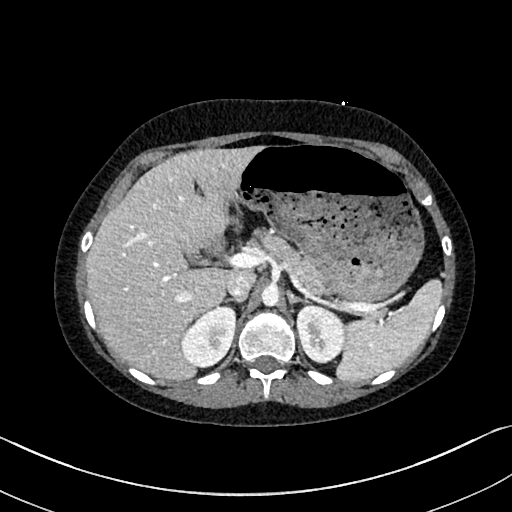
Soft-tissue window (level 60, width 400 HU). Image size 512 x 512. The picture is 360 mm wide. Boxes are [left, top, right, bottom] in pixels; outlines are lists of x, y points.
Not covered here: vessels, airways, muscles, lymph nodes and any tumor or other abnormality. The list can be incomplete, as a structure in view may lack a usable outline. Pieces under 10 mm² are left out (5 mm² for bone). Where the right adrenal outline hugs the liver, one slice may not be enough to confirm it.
Transverse CT slice, boy aged 13, contrast given.
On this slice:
[{"structure": "vertebral canal", "location": ["[255, 354, 278, 373]"]},
{"structure": "liver", "location": ["outline 253,146 261,147 242,167 235,189 221,206 222,232 198,252 185,252 183,255 191,270 252,270 253,283 251,285 243,279 227,280 223,285 222,301 196,316 182,332 179,351 184,360 196,369 192,377 184,380 158,377 134,367 119,357 106,342 88,294 88,255 104,218 147,171 177,154"]},
{"structure": "spleen", "location": ["outline 432,279 439,280 441,294 431,326 422,341 400,363 381,373 358,380 339,378 336,369 344,355 345,326 361,320 386,322 399,313 419,289"]},
{"structure": "stomach", "location": ["outline 301,144 344,146 386,166 405,183 423,226 424,246 413,272 385,299 355,301 336,294 324,294 324,284 300,246 277,232 265,215 247,205 240,206 238,230 230,229 224,223 223,206 237,189 239,176 250,159 266,146"]},
{"structure": "pancreas", "location": ["outline 262,237 281,238 302,255 311,265 319,278 323,287 322,293 319,295 310,293 289,265 280,263 273,259 265,250 260,239", "[363, 308, 387, 319]"]},
{"structure": "duodenum", "location": ["[202, 235, 227, 257]"]},
{"structure": "right adrenal", "location": ["[224, 298, 241, 302]"]},
{"structure": "left adrenal", "location": ["[286, 289, 312, 304]"]},
{"structure": "right kidney", "location": ["[181, 306, 235, 367]"]},
{"structure": "left kidney", "location": ["[297, 306, 344, 363]"]},
{"structure": "bone", "location": ["[82, 232, 92, 251]", "[84, 302, 95, 327]", "[130, 368, 153, 383]", "[198, 373, 219, 384]", "[239, 313, 293, 361]", "outline 252,369 256,369 266,375 276,370 283,370 284,373 280,378 275,377 270,381 269,391 266,396 264,394 263,382 258,377 254,378 250,375 250,370", "[308, 371, 331, 384]", "[373, 370, 393, 383]", "[422, 196, 431, 204]", "[432, 306, 444, 329]", "[442, 237, 451, 254]"]},
{"structure": "body surface (skin)", "location": ["outline 220,98 319,100 354,106 392,122 425,153 465,217 475,257 473,297 467,323 455,352 436,375 387,403 347,417 300,425 235,427 182,421 137,407 105,387 76,358 62,333 54,302 56,254 72,209 106,161 137,128 173,108"]}]